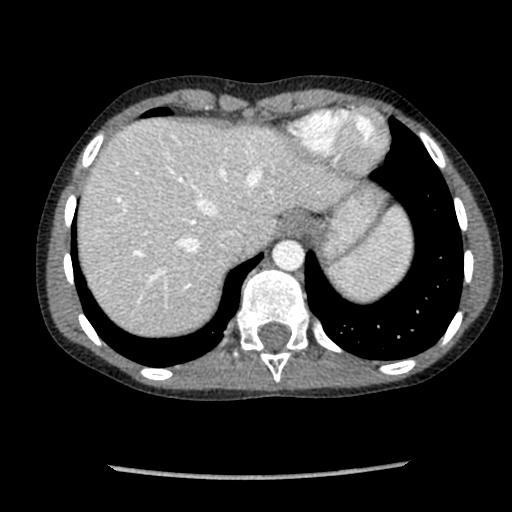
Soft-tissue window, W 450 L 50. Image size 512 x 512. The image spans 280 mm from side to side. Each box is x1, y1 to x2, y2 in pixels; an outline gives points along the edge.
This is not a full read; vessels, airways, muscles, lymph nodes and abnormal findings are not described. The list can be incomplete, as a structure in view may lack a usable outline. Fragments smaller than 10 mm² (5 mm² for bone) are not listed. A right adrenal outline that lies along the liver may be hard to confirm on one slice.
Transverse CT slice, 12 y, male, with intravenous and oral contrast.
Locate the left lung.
Outline [391, 119, 401, 123, 419, 140, 445, 183, 459, 228, 463, 272, 457, 307, 440, 336, 413, 355, 378, 359, 353, 353, 327, 334, 308, 302, 306, 257, 309, 253, 313, 255, 324, 279, 342, 300, 360, 307, 380, 302, 405, 280, 412, 269, 417, 247, 413, 220, 400, 199, 376, 178, 385, 166, 392, 146].
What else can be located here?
- Right lung: outline [74, 255, 85, 287, 111, 323, 137, 338, 155, 340, 180, 338, 202, 329, 218, 311, 230, 272, 252, 258, 258, 256, 259, 260, 241, 282, 237, 308, 227, 321, 218, 342, 192, 359, 171, 365, 153, 366, 123, 355, 99, 335, 84, 312, 76, 287]; x1=150 y1=109 x2=166 y2=115
- Liver: outline [156, 118, 216, 127, 264, 126, 276, 132, 313, 167, 358, 181, 324, 210, 295, 205, 281, 211, 271, 239, 225, 271, 219, 299, 210, 317, 190, 331, 170, 336, 140, 335, 116, 323, 93, 294, 80, 263, 77, 245, 82, 191, 102, 150, 113, 136, 130, 124]
- Spinal canal: outline [272, 323, 284, 326, 289, 333, 289, 339, 287, 343, 284, 346, 277, 349, 270, 349, 266, 347, 260, 339, 261, 329, 264, 326]
- Esophagus: outline [291, 209, 300, 209, 304, 210, 307, 213, 307, 220, 302, 226, 297, 228, 287, 228, 282, 224, 282, 215, 286, 211]
- Heart: outline [338, 107, 368, 108, 378, 112, 385, 120, 389, 134, 388, 148, 373, 170, 353, 175, 331, 171, 307, 159, 284, 135, 284, 126, 299, 116, 315, 110]
- Stomach: outline [366, 187, 375, 188, 381, 194, 382, 208, 379, 218, 369, 231, 346, 253, 332, 261, 325, 262, 321, 258, 322, 241, 337, 204, 349, 193]
- Spleen: outline [393, 205, 402, 209, 409, 223, 412, 236, 409, 264, 398, 282, 379, 297, 368, 302, 350, 299, 335, 287, 326, 270, 362, 242]
- Bones: x1=63 y1=254 x2=72 y2=283; x1=64 y1=195 x2=75 y2=226; x1=78 y1=314 x2=100 y2=345; outline [99, 135, 103, 137, 99, 149, 91, 163, 87, 166, 84, 166, 82, 164, 82, 158, 85, 149, 91, 141]; x1=141 y1=368 x2=171 y2=380; outline [266, 270, 291, 276, 299, 285, 307, 314, 305, 328, 307, 344, 303, 348, 287, 347, 292, 334, 291, 328, 275, 319, 257, 327, 257, 336, 263, 346, 260, 350, 245, 350, 242, 347, 238, 314, 243, 305, 244, 289, 251, 278]; outline [284, 352, 288, 353, 289, 356, 281, 369, 279, 380, 276, 381, 274, 379, 272, 371, 261, 358, 261, 355, 263, 353, 276, 355]; x1=314 y1=323 x2=340 y2=351; outline [407, 360, 412, 360, 414, 362, 414, 365, 406, 372, 399, 374, 389, 374, 381, 370, 381, 367, 384, 365]; outline [421, 132, 429, 137, 442, 153, 445, 164, 442, 167, 439, 166, 432, 158, 420, 136]; x1=443 y1=312 x2=461 y2=343; x1=455 y1=198 x2=467 y2=229; x1=464 y1=251 x2=473 y2=281
- Skin surface: outline [186, 75, 246, 82, 304, 75, 346, 76, 386, 86, 414, 106, 469, 165, 489, 200, 499, 233, 502, 254, 499, 297, 485, 327, 467, 350, 434, 376, 397, 389, 350, 397, 263, 397, 231, 401, 194, 401, 145, 393, 115, 381, 69, 355, 48, 331, 36, 289, 38, 227, 54, 178, 80, 136, 115, 98, 151, 80]